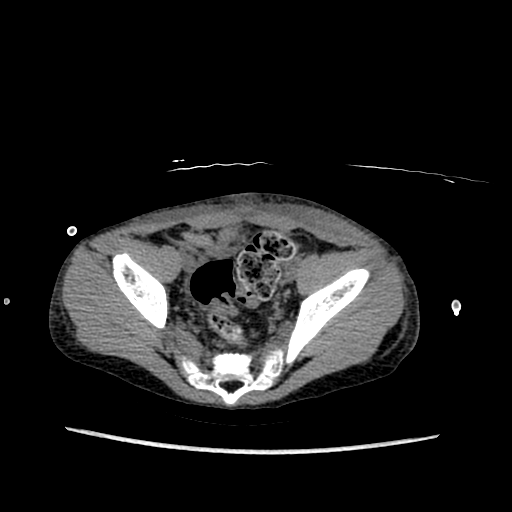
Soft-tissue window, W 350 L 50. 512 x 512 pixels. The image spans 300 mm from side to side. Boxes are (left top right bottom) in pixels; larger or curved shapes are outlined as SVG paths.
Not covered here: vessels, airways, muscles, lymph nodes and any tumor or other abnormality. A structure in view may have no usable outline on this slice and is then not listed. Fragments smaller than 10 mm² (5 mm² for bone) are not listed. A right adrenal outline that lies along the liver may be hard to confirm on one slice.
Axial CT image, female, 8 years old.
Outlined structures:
[{"structure": "small bowel", "location": ["outline M185 230L193 232H206L210 234L217 242L225 245H235L237 249L229 255H212L203 248L186 241L180 235V233Z"]},
{"structure": "large bowel", "location": ["outline M265 229L287 234L297 244L295 255L279 262L282 273L271 297L257 307H247L233 316L220 309L200 307L188 291L191 272L206 260L233 256L257 232Z"]},
{"structure": "bladder", "location": ["outline M232 226L238 227L239 237L232 242L220 241L217 238L219 231L224 228Z"]},
{"structure": "rectum", "location": ["outline M209 312L223 314L235 321L242 328L247 337V346L244 348H239L218 336L212 330L208 323L207 315Z"]},
{"structure": "bone", "location": ["outline M124 253L163 287L166 295V318L162 327L154 325L145 318L120 289L113 273V259L116 255Z", "outline M224 354H238L248 357L249 361L246 366V372L255 380L264 371L266 362L274 354L281 356V368L271 385L264 389H251L243 393L232 403H228L214 391L196 387L191 383L189 380L190 374L185 370L183 365V362H191L203 374L213 372L216 365L214 362L215 358Z with a hole M232 379H241L245 384L232 394H228L217 385L220 381Z", "outline M355 269H364L368 273L357 295L333 315L302 347L296 356L288 362L286 360L288 346L302 302Z"]},
{"structure": "body surface (skin)", "location": ["outline M240 192L286 194L322 204L368 228L398 253L417 293L419 332L411 350L390 373L360 385L272 409H216L181 403L145 391L71 359L56 346L48 325L50 299L58 273L79 238L145 212Z"]}]